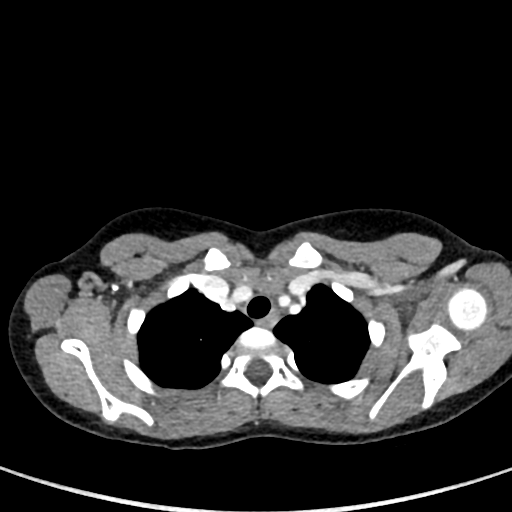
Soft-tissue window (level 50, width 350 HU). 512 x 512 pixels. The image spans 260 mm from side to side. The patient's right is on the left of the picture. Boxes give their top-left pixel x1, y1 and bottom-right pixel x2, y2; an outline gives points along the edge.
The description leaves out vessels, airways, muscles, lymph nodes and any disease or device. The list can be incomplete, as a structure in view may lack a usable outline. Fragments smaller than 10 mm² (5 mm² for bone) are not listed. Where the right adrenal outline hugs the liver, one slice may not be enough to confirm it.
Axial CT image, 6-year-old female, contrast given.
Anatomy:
Spinal canal at x1=244 y1=359 x2=272 y2=387. The right lung is at outline [191, 289, 224, 312, 243, 314, 251, 325, 221, 355, 219, 370, 207, 383, 199, 387, 160, 385, 142, 367, 138, 334, 151, 311]. Left lung: outline [318, 285, 330, 290, 354, 310, 367, 331, 369, 341, 357, 367, 350, 377, 342, 381, 320, 381, 305, 375, 296, 362, 294, 350, 274, 331, 282, 320, 288, 316, 297, 316, 308, 305, 308, 294]. Esophagus at x1=259 y1=311 x2=277 y2=328. The bones are at outline [67, 339, 78, 339, 85, 344, 88, 349, 92, 369, 101, 385, 107, 392, 120, 401, 134, 405, 144, 410, 153, 421, 150, 425, 138, 416, 126, 411, 122, 411, 114, 420, 107, 419, 103, 415, 102, 403, 99, 394, 88, 376, 84, 364, 77, 356, 65, 352, 61, 347, 62, 342]; outline [125, 360, 131, 362, 147, 378, 150, 383, 152, 391, 151, 393, 140, 389, 130, 379, 124, 365]; x1=128 y1=309 x2=144 y2=333; x1=168 y1=278 x2=191 y2=297; x1=205 y1=248 x2=229 y2=270; outline [246, 355, 249, 356, 249, 359, 245, 363, 242, 373, 244, 377, 259, 391, 272, 376, 273, 368, 271, 364, 264, 358, 264, 356, 271, 355, 281, 358, 283, 364, 301, 383, 301, 387, 291, 388, 286, 385, 278, 385, 264, 395, 258, 391, 254, 396, 238, 387, 225, 385, 222, 382, 233, 367, 236, 358]; x1=240 y1=328 x2=274 y2=347; x1=287 y1=352 x2=296 y2=369; x1=289 y1=242 x2=321 y2=267; x1=332 y1=282 x2=352 y2=301; x1=332 y1=379 x2=367 y2=398; x1=368 y1=321 x2=384 y2=345; outline [435, 324, 449, 332, 459, 342, 460, 347, 449, 351, 442, 357, 446, 369, 446, 377, 435, 393, 431, 403, 427, 407, 422, 405, 425, 395, 424, 371, 421, 367, 418, 367, 408, 372, 399, 380, 377, 413, 371, 418, 370, 412, 374, 405, 412, 358, 413, 350, 409, 345, 409, 337, 424, 332]; x1=449 y1=289 x2=485 y2=329. Skin surface at outline [148, 207, 188, 210, 252, 228, 272, 227, 340, 210, 397, 209, 429, 218, 473, 244, 508, 256, 511, 261, 510, 382, 443, 425, 401, 439, 367, 445, 335, 447, 278, 438, 254, 438, 207, 449, 184, 450, 115, 441, 82, 431, 50, 412, 23, 379, 9, 344, 12, 308, 25, 284, 39, 269, 79, 247, 114, 218].